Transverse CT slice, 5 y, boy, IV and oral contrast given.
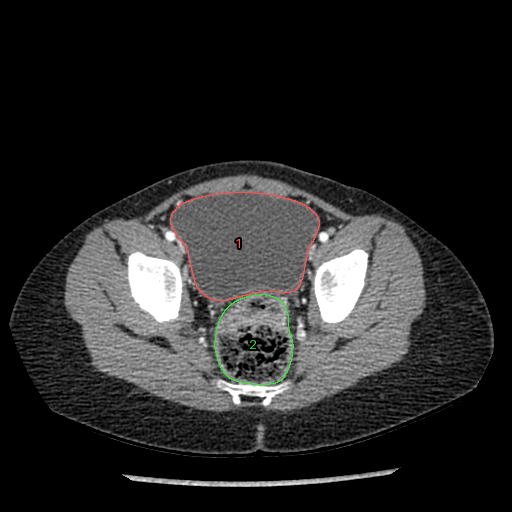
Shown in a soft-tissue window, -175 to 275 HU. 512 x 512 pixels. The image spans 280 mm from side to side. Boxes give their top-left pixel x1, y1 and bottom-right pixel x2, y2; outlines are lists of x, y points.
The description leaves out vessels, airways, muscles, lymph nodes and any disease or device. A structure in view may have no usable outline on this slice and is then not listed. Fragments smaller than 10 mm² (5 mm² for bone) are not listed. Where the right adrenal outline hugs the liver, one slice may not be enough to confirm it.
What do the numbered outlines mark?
1: urinary bladder
2: rectum
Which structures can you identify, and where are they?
| Structure | Location |
|---|---|
| Urinary bladder | outline [228, 192, 265, 193, 288, 198, 306, 205, 317, 215, 319, 226, 307, 252, 297, 289, 289, 292, 260, 291, 228, 300, 215, 300, 197, 288, 186, 247, 172, 228, 170, 217, 183, 202] |
| Rectum | outline [259, 294, 273, 296, 284, 303, 293, 344, 287, 372, 281, 380, 269, 384, 245, 383, 229, 378, 221, 369, 214, 348, 216, 328, 224, 310, 240, 298] |
| Bones | outline [135, 252, 170, 261, 179, 270, 182, 291, 176, 318, 159, 322, 135, 301, 131, 294, 128, 279, 128, 258]; outline [220, 380, 234, 385, 241, 384, 258, 386, 278, 386, 280, 384, 287, 383, 287, 388, 275, 394, 266, 405, 263, 403, 266, 398, 265, 395, 249, 395, 245, 393, 239, 393, 237, 395, 239, 398, 239, 403, 235, 403, 233, 401, 233, 396, 227, 390, 223, 389, 222, 386, 219, 387, 217, 385, 217, 383]; outline [355, 249, 363, 250, 367, 254, 363, 287, 353, 308, 342, 320, 333, 323, 324, 321, 314, 289, 317, 271, 324, 263, 347, 255] |
| Skin surface | outline [231, 160, 280, 162, 359, 188, 389, 203, 443, 243, 474, 280, 491, 318, 493, 345, 475, 385, 454, 401, 387, 432, 362, 441, 297, 455, 254, 453, 207, 457, 166, 451, 96, 431, 52, 409, 34, 383, 12, 331, 12, 310, 32, 270, 67, 233, 110, 204, 178, 172] |